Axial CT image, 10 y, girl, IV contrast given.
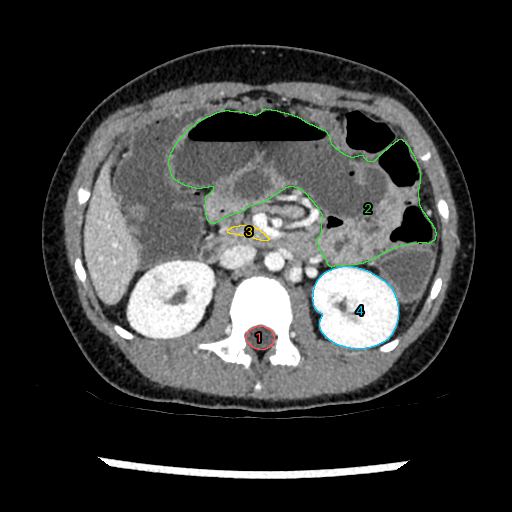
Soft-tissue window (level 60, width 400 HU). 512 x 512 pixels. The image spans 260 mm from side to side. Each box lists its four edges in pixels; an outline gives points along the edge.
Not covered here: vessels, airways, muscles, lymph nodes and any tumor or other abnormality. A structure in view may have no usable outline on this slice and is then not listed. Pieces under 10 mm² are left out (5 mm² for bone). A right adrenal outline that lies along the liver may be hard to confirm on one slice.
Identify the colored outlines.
1: spinal canal
2: small intestine
3: pancreas
4: left kidney
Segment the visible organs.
Liver: outline (106, 164) (109, 164) (108, 177) (113, 197) (139, 251) (134, 271) (123, 293) (112, 304) (105, 302) (94, 287) (84, 246) (84, 230) (90, 202) (99, 174)
Large intestine: outline (260, 98) (271, 98) (275, 106) (262, 107) (256, 112) (219, 109) (195, 120) (174, 142) (167, 155) (167, 171) (175, 183) (194, 189) (201, 195) (201, 234) (194, 257) (166, 258) (141, 269) (142, 251) (122, 211) (115, 188) (116, 169) (136, 131) (156, 120) (199, 106) (225, 101) (247, 103); outline (293, 104) (325, 112) (358, 109) (373, 119) (387, 122) (395, 137) (372, 159) (368, 159) (363, 153) (350, 155) (334, 144) (327, 130) (299, 115) (293, 108); left=379, top=245, right=434, bottom=302
Right kidney: outline (175, 260) (199, 262) (212, 270) (211, 297) (199, 322) (188, 333) (166, 339) (149, 337) (137, 331) (128, 320) (130, 295) (149, 270)
Small intestine: outline (265, 108) (292, 114) (325, 130) (331, 143) (351, 157) (363, 155) (368, 161) (373, 161) (398, 139) (405, 141) (419, 167) (419, 204) (435, 228) (435, 239) (429, 243) (401, 245) (363, 263) (331, 267) (316, 241) (321, 233) (322, 215) (308, 196) (293, 186) (215, 223) (209, 222) (205, 214) (205, 196) (213, 187) (195, 188) (175, 180) (168, 166) (170, 152) (191, 126) (207, 116) (224, 110) (254, 115)
Duodenum: outline (295, 232) (307, 233) (315, 242) (316, 250) (314, 254) (307, 259) (300, 259) (295, 256) (284, 245) (267, 248) (247, 243) (237, 243) (228, 246) (220, 254) (218, 259) (212, 263) (200, 261) (198, 258) (198, 252) (201, 246) (219, 235) (225, 234) (256, 241) (270, 242)
Pancreas: outline (239, 225) (254, 226) (263, 232) (269, 239) (260, 240) (252, 237) (227, 232) (229, 228)
Spinal canal: left=245, top=325, right=274, bottom=349
Left kidney: outline (341, 266) (367, 270) (392, 288) (398, 305) (398, 319) (392, 334) (385, 341) (371, 347) (350, 348) (332, 342) (321, 332) (319, 321) (322, 314) (314, 308) (312, 299) (314, 285) (324, 272)
Skeleton: left=74, top=259, right=85, bottom=281; left=78, top=188, right=89, bottom=203; left=114, top=326, right=132, bottom=338; outline (249, 278) (273, 279) (287, 292) (291, 309) (288, 335) (299, 354) (296, 365) (271, 362) (270, 356) (276, 352) (278, 336) (270, 327) (263, 324) (253, 325) (244, 333) (246, 344) (243, 352) (250, 357) (247, 367) (242, 363) (226, 361) (215, 352) (199, 347) (200, 344) (218, 342) (230, 335) (232, 300) (238, 286); left=380, top=340, right=398, bottom=352; left=421, top=153, right=429, bottom=160; left=430, top=278, right=442, bottom=298; left=438, top=200, right=448, bottom=218
Outer skin contour: outline (231, 44) (269, 44) (316, 50) (384, 72) (418, 98) (459, 163) (471, 199) (475, 229) (473, 266) (463, 303) (449, 336) (431, 363) (408, 382) (376, 399) (351, 405) (272, 413) (201, 409) (137, 399) (113, 387) (96, 372) (78, 347) (54, 300) (44, 266) (42, 218) (52, 177) (75, 132) (97, 105) (140, 74) (184, 54)